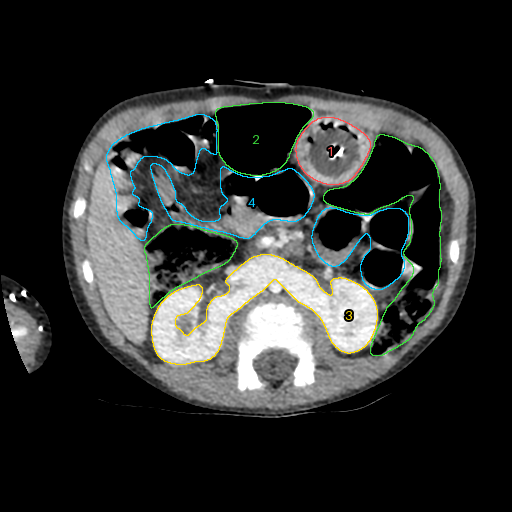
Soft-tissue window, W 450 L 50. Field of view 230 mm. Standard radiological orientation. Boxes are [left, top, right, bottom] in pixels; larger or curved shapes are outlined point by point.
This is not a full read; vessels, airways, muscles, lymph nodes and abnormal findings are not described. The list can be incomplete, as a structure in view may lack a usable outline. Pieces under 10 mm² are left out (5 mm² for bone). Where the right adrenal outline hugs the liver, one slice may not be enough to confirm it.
Pediatric CT, axial slice, male aged 5, IV contrast given.
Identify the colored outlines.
1: stomach
2: large intestine
3: right and left kidneys
4: small intestine
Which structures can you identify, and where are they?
- Liver: outline 101,162 111,181 115,217 136,239 145,261 148,320 141,343 135,343 126,336 110,316 90,254 90,198 94,175
- Stomach: outline 321,117 343,120 363,132 370,141 370,148 362,165 351,179 343,183 326,184 317,181 307,175 298,163 295,151 297,140 312,121
- Duodenum: [245, 242, 262, 254]
- Small intestine: outline 195,114 204,114 215,121 216,154 202,148 194,171 189,175 179,172 165,159 156,156 144,156 130,172 135,187 132,193 139,198 138,204 152,212 146,237 140,240 117,216 116,193 106,154 111,145 126,134; outline 152,163 165,169 175,190 176,200 192,216 202,221 217,220 220,217 219,208 227,200 220,188 222,166 248,177 268,176 292,168 308,182 314,197 310,208 300,219 273,219 251,237 238,237 172,220 158,195 150,169; outline 329,207 360,215 370,215 386,208 405,211 408,216 408,234 401,250 404,268 397,279 382,289 374,289 364,283 360,264 370,248 370,238 366,233 339,265 328,265 318,256 312,243 312,230 318,215
- Large intestine: outline 170,224 190,225 223,234 236,240 237,246 227,262 176,287 151,308 144,246; outline 262,102 306,106 313,111 313,116 300,131 289,157 280,168 262,175 240,173 226,165 219,155 215,111 223,106; outline 379,134 422,148 435,163 440,183 441,261 438,283 432,293 434,305 429,314 408,340 382,355 372,355 370,346 386,307 413,272 412,265 403,254 410,241 409,207 413,197 407,195 364,214 330,205 323,200 323,195 329,189 345,186 358,175
- Right and left kidneys: outline 260,254 278,256 306,271 330,295 330,281 338,277 366,289 377,309 375,329 367,344 350,353 339,350 331,342 320,318 274,279 227,318 219,349 210,359 186,364 161,359 154,349 151,335 152,320 160,303 178,289 196,284 202,287 195,305 175,319 176,326 187,335 206,319 210,301 229,290 226,278 249,258
- Bones: [13, 328, 25, 337]; [73, 199, 85, 217]; [82, 261, 93, 282]; outline 269,303 291,306 301,316 303,322 301,337 310,344 314,380 310,384 296,386 294,371 299,357 285,347 274,346 263,349 252,360 252,367 262,384 261,387 240,390 237,369 238,347 239,343 249,336 245,326 248,315 256,306; [449, 240, 459, 262]
- Skin surface: outline 7,284 18,286 28,292 37,301 47,317 50,329 50,342 46,354 38,362 32,363 26,360 15,341 1,301 3,296 1,287; outline 205,83 312,86 388,100 425,117 456,150 469,176 475,200 475,248 469,279 455,313 442,331 412,361 385,381 347,399 296,415 231,415 191,405 157,389 111,355 88,328 70,289 62,245 64,199 81,146 96,122 115,105 141,94